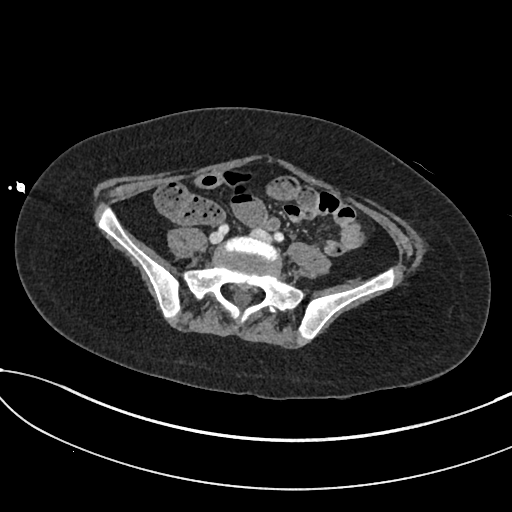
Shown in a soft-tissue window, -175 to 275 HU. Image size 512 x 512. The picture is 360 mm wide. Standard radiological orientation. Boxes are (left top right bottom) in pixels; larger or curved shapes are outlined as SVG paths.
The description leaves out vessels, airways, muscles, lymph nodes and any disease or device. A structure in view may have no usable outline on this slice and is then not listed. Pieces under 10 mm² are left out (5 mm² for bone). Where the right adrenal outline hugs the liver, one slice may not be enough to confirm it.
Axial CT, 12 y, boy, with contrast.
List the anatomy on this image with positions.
The large intestine is at outline M171 181L180 182L192 193L216 202L224 210L226 215L225 220L220 224H196L184 227L163 216L156 209L152 195L157 188Z; outline M224 169L250 173L252 177L248 182H241L232 188L225 182H223L217 187L204 189L199 187L194 182V179L200 174L209 171Z. Small intestine: outline M240 184H243L250 188L255 197L264 203L267 214L270 217H279L281 224L278 229L272 230L266 227L251 228L241 223L235 217L230 206V196L233 190Z; outline M280 175L293 176L303 184L334 194L353 206L367 233L364 243L340 256L326 254L323 250L324 241L326 239L340 241L342 239L340 228L330 214H320L313 221L305 219L298 224L290 220L282 209V205H294L297 202L292 199H273L267 195L264 188L267 182Z. The skeleton is at outline M108 209L115 217L128 240L176 280L179 308L172 316L168 317L164 314L150 277L137 257L115 237L100 227L99 222L102 215Z; outline M212 268H225L249 276H271L300 292L301 297L292 307L284 309L274 307L272 309L266 305L243 318L247 309L260 304L264 300L266 293L258 285L245 281H228L223 283L219 290L221 295L238 310V315L234 316L213 292L208 291L201 297H198L191 290L184 277L188 272Z; outline M236 238H252L264 242L272 247L275 251V257L272 259L257 253L227 249L226 245Z; outline M390 270L393 273V280L389 287L378 289L353 299L335 311L312 337L307 338L302 334L300 327L306 313V309L313 300L323 296L352 290Z. Outer skin contour at outline M230 106L302 114L353 130L413 167L457 207L481 244L490 284L489 308L483 331L473 349L457 366L439 377L410 387L382 389L345 399L274 401L200 389L128 369L76 345L42 317L24 289L14 251L16 225L24 198L42 173L66 150L97 134L177 112Z.